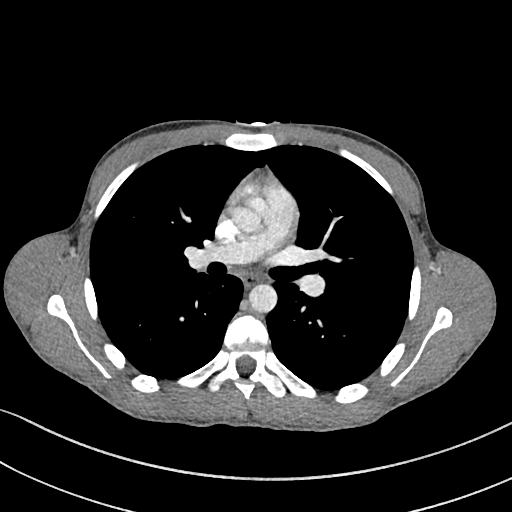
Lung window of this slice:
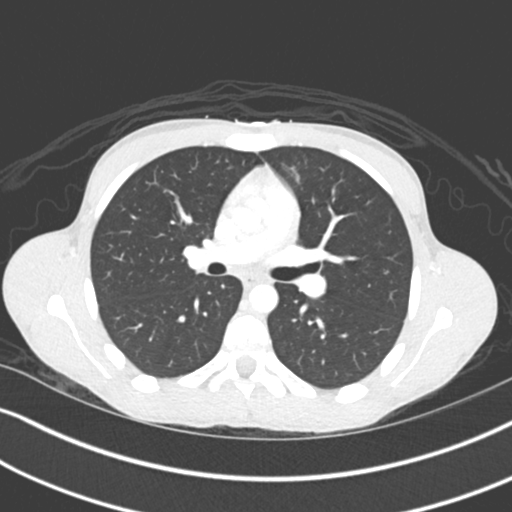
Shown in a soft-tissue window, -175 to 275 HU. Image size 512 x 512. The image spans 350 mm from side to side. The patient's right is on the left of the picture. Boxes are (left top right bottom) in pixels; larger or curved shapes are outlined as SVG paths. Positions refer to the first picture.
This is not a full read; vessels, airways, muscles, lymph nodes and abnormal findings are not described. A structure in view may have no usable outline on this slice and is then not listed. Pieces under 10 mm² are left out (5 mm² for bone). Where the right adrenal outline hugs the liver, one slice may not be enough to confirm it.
Axial CT image, 16-year-old male, contrast given.
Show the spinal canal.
At (236 354 254 373).
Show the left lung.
Outline M277 146L320 148L358 166L393 199L411 241L413 268L407 314L401 331L375 369L362 379L337 389H320L291 371L276 356L268 333L266 317L278 302L275 280L270 275L273 268L303 266L322 260L342 261L341 257L324 250V244L341 215L332 218L317 247L306 249L296 243L300 220L298 203L267 164H258L260 151Z with a hole M316 272L325 279L326 288L320 296L311 298L301 292L293 280L305 273Z.
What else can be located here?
Right lung: outline M187 146H224L251 153L256 167L246 173L227 196L217 216L213 237L205 238L200 246L187 245L183 249L187 265L197 274H206L208 267L218 262L225 267L227 274L241 281L243 291L237 310L227 323L219 350L206 363L178 377H155L134 365L113 343L102 324L90 275V243L96 223L127 179L151 160Z with a hole M178 204L192 219L190 224L181 218Z
Heart: outline M257 173L275 177L295 200L298 221L293 247L289 256L277 265L229 264L222 260L216 250L218 219L237 185L245 177Z
Esophagus: (242 272 268 290)
Bones: outline M56 294L61 296L67 314L74 324L80 341L90 355L107 372L110 376L109 377H106L101 372L78 345L73 335V332L67 322L60 317L54 316L48 312V300L51 296Z; (84 279 96 319); outline M134 164L135 166L132 171L118 186L100 213L96 215L95 214L98 203L110 184L125 169Z; (104 344 124 368); (132 375 158 392); outline M246 350L271 352L283 366L313 389L314 396L296 395L281 379L279 380L285 392L280 397L274 395L260 381L255 382L250 379V376L255 371L257 362L247 353L235 359V369L238 377L236 379H224L215 390H212L210 385L227 367L226 363L196 386L190 387L179 383L181 378L205 366L220 351L230 353Z; (224 316 267 349); (226 133 276 150); (235 382 253 398); (336 384 367 403); outline M342 150H345L357 156L369 164L387 182L391 189V192L381 185L365 169L344 156L341 153Z; outline M398 344L404 345L401 357L388 373L382 375V363L388 354Z; outline M441 307H444L451 312V324L446 328H442L434 332L428 338L416 362L407 373L393 386L391 384L392 382L413 361L422 345L424 338L433 325L437 311Z; (409 268 420 319)
Skin surface: outline M176 120L334 126L368 136L391 149L407 163L419 182L433 235L446 247L472 260L488 277L495 297V314L487 335L464 364L440 386L371 423L335 431L143 421L124 413L53 368L33 350L12 317L1 292L4 273L25 244L65 228L76 218L94 168L115 144L148 126Z